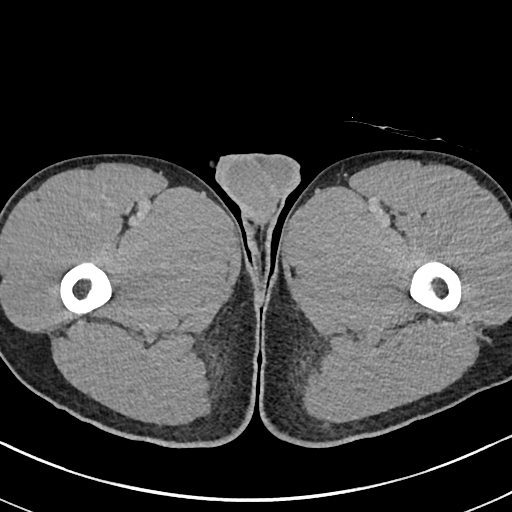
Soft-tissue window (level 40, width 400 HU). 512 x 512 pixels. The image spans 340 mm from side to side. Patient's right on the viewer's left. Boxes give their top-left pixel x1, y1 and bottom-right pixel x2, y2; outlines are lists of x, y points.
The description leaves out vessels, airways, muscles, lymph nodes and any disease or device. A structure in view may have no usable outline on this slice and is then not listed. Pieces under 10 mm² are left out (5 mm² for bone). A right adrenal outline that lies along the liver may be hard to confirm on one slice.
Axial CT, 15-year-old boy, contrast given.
On this slice:
| Organ or tissue | Where |
|---|---|
| Gonad (testis) | outline [256, 155, 282, 156, 292, 161, 296, 169, 295, 181, 288, 192, 283, 196, 276, 192, 273, 207, 267, 213, 262, 214, 253, 211, 234, 198, 224, 187, 222, 180, 226, 168, 233, 161, 245, 158, 254, 162]; 13.8 cm² |
| Bones | x1=60 y1=263 x2=111 y2=313; x1=410 y1=261 x2=461 y2=311 |
| Skin surface | outline [397, 148, 439, 150, 465, 158, 510, 194, 510, 381, 395, 431, 336, 447, 305, 447, 290, 443, 275, 436, 260, 421, 253, 420, 226, 443, 179, 449, 132, 441, 89, 425, 36, 395, 1, 362, 0, 210, 17, 189, 40, 170, 79, 156, 137, 154, 172, 162, 209, 179, 215, 163, 224, 156, 264, 153, 291, 158, 302, 176, 309, 180, 350, 156] |